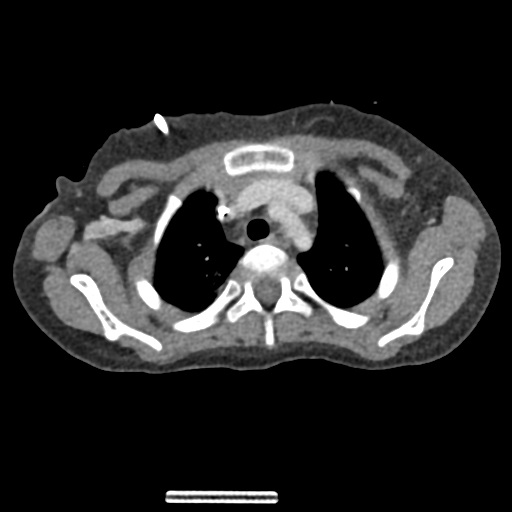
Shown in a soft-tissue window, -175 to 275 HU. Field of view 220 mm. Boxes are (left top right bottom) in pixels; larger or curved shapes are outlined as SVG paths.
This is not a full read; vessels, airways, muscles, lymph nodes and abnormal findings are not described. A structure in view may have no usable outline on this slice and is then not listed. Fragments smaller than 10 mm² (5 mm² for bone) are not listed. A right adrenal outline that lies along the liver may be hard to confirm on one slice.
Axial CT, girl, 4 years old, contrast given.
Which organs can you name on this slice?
Right lung, thymus, vertebral canal, esophagus and left lung.
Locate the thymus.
Outline M291 170L297 172L300 175V182L298 184L291 179L285 177H262L249 182L243 188L235 200H232L229 196V187L231 182L240 176L256 172L281 173Z; area 1.3 cm².
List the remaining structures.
Right lung: outline M197 191L215 197L214 214L225 239L239 246L242 253L216 288L213 299L204 308L189 311L163 298L156 288L154 276L158 248L172 218L186 199Z; area 12.5 cm²
Vertebral canal: (255 279 280 306)
Esophagus: (259 232 290 249)
Left lung: outline M323 174L341 187L361 213L379 259V278L372 291L350 305H338L319 294L299 261L300 255L314 247L320 234L318 183Z; area 11.8 cm²
Bone: outline M77 274L86 275L92 279L99 290L105 307L119 321L130 328L151 336L160 343L161 348L157 350L149 344L126 333L121 334L115 339H109L105 335L101 320L85 295L70 281V278Z; (137 280 159 309); outline M171 196H175L180 201V203L169 216L156 242L154 240L156 228L159 220L168 205Z; outline M231 280L237 283L239 286V291L216 313L214 321L210 325L198 330L188 332L181 331L174 327V325L177 322L195 316L206 310L221 295Z; (224 145 293 175); outline M246 282L250 283L253 296L259 303L261 311L250 309L234 321H230L228 318V312L244 294V285Z; (242 245 285 272); (266 319 273 344); outline M283 276L289 280L291 291L310 309V312L308 314L292 310H282L278 312L274 311L276 304L282 294V286L280 279Z; outline M301 273L305 276L309 286L322 302L340 310L365 316L367 318L366 321L363 324L353 328L346 327L337 323L328 309L322 303L304 291L294 287L296 278Z; outline M447 257H450L453 260V263L451 267L439 279L433 291L423 315V329L421 332L418 334H404L398 336L380 346L378 342L383 336L408 322L420 309L430 287L431 273L433 267L438 261Z; (379 263 397 297)
Body surface (skin): outline M318 102L358 108L407 130L452 164L485 207L499 240V273L481 318L454 349L425 363L387 369H362L303 359L261 369L208 368L130 373L102 369L71 355L32 320L14 285V258L20 239L34 217L56 196L57 180L60 177L79 180L96 151L113 134L148 121L164 130L167 119L176 114H260Z